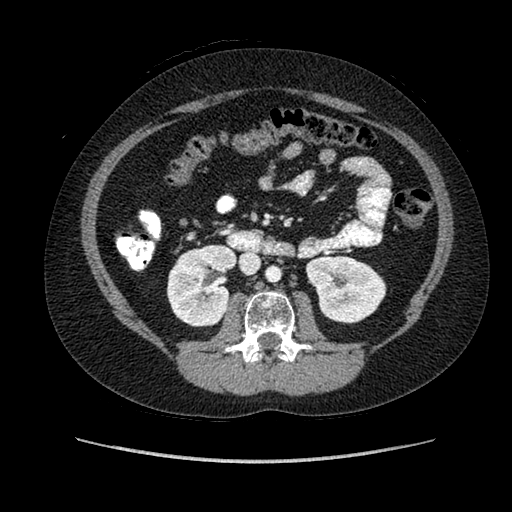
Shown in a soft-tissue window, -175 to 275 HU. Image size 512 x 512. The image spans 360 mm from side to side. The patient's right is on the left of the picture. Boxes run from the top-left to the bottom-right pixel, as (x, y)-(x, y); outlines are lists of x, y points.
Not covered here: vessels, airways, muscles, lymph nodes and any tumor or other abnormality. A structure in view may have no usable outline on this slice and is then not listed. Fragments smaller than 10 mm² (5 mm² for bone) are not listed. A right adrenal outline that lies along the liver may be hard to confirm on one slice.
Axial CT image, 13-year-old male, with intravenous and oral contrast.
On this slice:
Large bowel: (112, 227)-(155, 271); outline (276, 98) (302, 110) (344, 120) (356, 127) (366, 125) (376, 132) (375, 143) (369, 148) (360, 149) (330, 141) (286, 135) (273, 147) (258, 154) (242, 154) (233, 146) (220, 144) (201, 158) (180, 183) (170, 182) (170, 162) (185, 149) (186, 142) (192, 136) (222, 131) (232, 135) (245, 134) (268, 113); (392, 188)-(436, 233)
Small bowel: (136, 209)-(159, 237); (214, 193)-(237, 215); outline (293, 140) (301, 140) (305, 142) (308, 147) (299, 156) (287, 161) (283, 160) (277, 168) (276, 178) (284, 183) (289, 181) (299, 172) (310, 167) (315, 167) (318, 171) (318, 176) (308, 195) (303, 198) (280, 191) (262, 191) (257, 183) (258, 176) (267, 171) (268, 162) (271, 157) (280, 152); outline (356, 154) (374, 156) (394, 182) (381, 243) (378, 246) (333, 248) (310, 257) (298, 257) (297, 243) (302, 237) (308, 234) (331, 237) (357, 217) (356, 193) (363, 178) (339, 170) (343, 158); (316, 146)-(339, 167)
Right kidney: outline (207, 245) (220, 245) (230, 249) (236, 260) (231, 268) (209, 270) (203, 277) (206, 293) (209, 293) (214, 286) (222, 286) (228, 291) (227, 305) (222, 317) (213, 324) (192, 325) (180, 319) (172, 310) (167, 292) (168, 276) (181, 254)
Duodenum: outline (241, 230) (257, 233) (267, 241) (285, 241) (291, 243) (294, 247) (295, 255) (271, 255) (252, 250) (237, 250) (227, 244) (226, 238) (229, 235)
Vertebral canal: (257, 331)-(281, 348)
Left kidney: outline (321, 256) (355, 258) (371, 267) (382, 278) (386, 291) (372, 313) (356, 322) (337, 321) (323, 314) (319, 307) (317, 289) (310, 282) (305, 269) (310, 260)
Bone: outline (259, 292) (275, 292) (287, 299) (293, 313) (294, 327) (291, 331) (291, 339) (296, 344) (310, 346) (308, 349) (300, 348) (291, 361) (286, 361) (280, 357) (285, 353) (280, 349) (282, 339) (272, 331) (263, 332) (257, 337) (259, 349) (257, 359) (254, 361) (246, 361) (243, 353) (238, 349) (233, 352) (226, 350) (226, 348) (239, 344) (244, 340) (246, 309) (252, 298)
Body surface (skin): outline (230, 48) (304, 50) (366, 68) (405, 93) (431, 121) (461, 163) (477, 198) (485, 227) (489, 254) (487, 298) (477, 329) (461, 354) (443, 372) (418, 389) (378, 407) (332, 417) (306, 417) (281, 411) (262, 411) (231, 419) (186, 417) (143, 407) (112, 392) (90, 376) (60, 340) (46, 303) (44, 252) (52, 211) (70, 167) (108, 116) (145, 81) (194, 56)